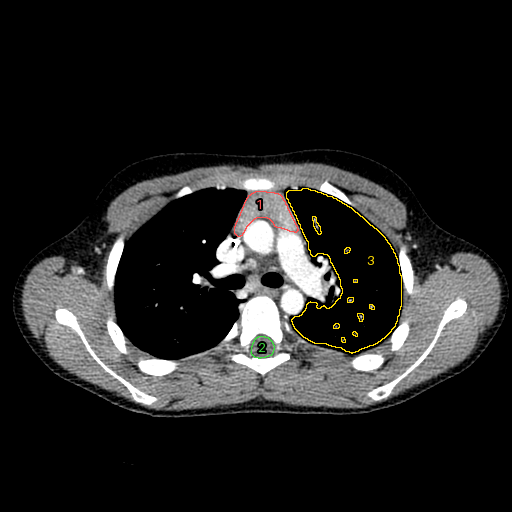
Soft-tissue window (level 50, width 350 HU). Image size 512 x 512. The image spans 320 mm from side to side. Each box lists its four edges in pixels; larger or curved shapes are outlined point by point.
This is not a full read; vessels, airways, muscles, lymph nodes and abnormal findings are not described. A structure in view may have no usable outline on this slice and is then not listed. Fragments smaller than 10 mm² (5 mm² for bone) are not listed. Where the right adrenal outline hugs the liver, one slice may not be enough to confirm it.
Axial CT image, boy, 11 years old, with intravenous and oral contrast.
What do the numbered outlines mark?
1: thymus
2: spinal canal
3: left lung
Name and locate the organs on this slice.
| Structure | Location |
|---|---|
| Spinal canal | outline (258, 336) (268, 337) (272, 341) (274, 349) (271, 355) (258, 358) (254, 357) (251, 354) (250, 352) (252, 343) (254, 339) |
| Right lung | outline (209, 188) (240, 190) (245, 196) (229, 230) (215, 248) (216, 262) (205, 272) (194, 271) (191, 283) (198, 290) (209, 292) (218, 287) (213, 283) (215, 280) (239, 275) (243, 284) (227, 290) (235, 297) (237, 316) (227, 332) (210, 347) (179, 357) (160, 357) (135, 344) (120, 325) (116, 309) (118, 267) (128, 243) (152, 219) (173, 202) |
| Left lung | outline (302, 188) (332, 196) (351, 207) (385, 237) (397, 258) (401, 275) (401, 306) (395, 326) (377, 343) (352, 353) (308, 340) (291, 321) (302, 313) (308, 302) (316, 302) (318, 308) (323, 305) (328, 308) (342, 292) (329, 257) (322, 253) (310, 254) (308, 242) (286, 198) (288, 190) |
| Thymus | outline (255, 191) (266, 191) (280, 194) (285, 201) (298, 230) (294, 232) (276, 227) (268, 218) (257, 217) (246, 227) (242, 235) (237, 236) (234, 233) (235, 223) (246, 198) |
| Esophagus | left=262, top=288, right=279, bottom=298 |
| Bones | outline (58, 309) (66, 309) (72, 313) (76, 318) (79, 328) (89, 347) (106, 367) (139, 391) (148, 396) (154, 397) (155, 400) (149, 404) (142, 401) (137, 401) (133, 397) (128, 388) (107, 371) (93, 357) (88, 351) (79, 334) (70, 326) (61, 324) (56, 319) (55, 313); outline (118, 241) (121, 241) (123, 246) (113, 275) (112, 284) (109, 286) (106, 278) (108, 259) (114, 245); outline (109, 321) (113, 322) (122, 333) (125, 347) (124, 353) (116, 347) (108, 332) (107, 323); outline (150, 359) (159, 359) (172, 362) (174, 364) (174, 367) (171, 371) (165, 374) (152, 375) (143, 371) (139, 366) (139, 363) (142, 360); left=179, top=187, right=190, bottom=195; left=226, top=324, right=237, bottom=339; outline (238, 354) (242, 354) (250, 359) (264, 359) (270, 357) (273, 358) (279, 354) (287, 354) (289, 355) (289, 358) (262, 374) (242, 363) (238, 363) (235, 361) (232, 358); outline (259, 296) (265, 296) (274, 303) (280, 323) (279, 328) (282, 334) (281, 340) (276, 342) (265, 333) (257, 333) (246, 346) (243, 346) (240, 341) (240, 336) (242, 333) (242, 314) (244, 307) (249, 301); outline (250, 179) (264, 179) (269, 181) (272, 184) (272, 186) (266, 189) (249, 189) (245, 187) (245, 182); left=320, top=182, right=349, bottom=202; outline (366, 354) (378, 355) (383, 359) (382, 362) (376, 368) (371, 370) (357, 369) (354, 366) (353, 361) (356, 358); outline (458, 299) (461, 299) (466, 303) (465, 311) (459, 317) (449, 320) (443, 326) (433, 346) (426, 356) (413, 369) (401, 378) (386, 396) (381, 397) (379, 399) (372, 398) (368, 394) (370, 392) (398, 378) (412, 366) (423, 354) (433, 341) (445, 311) (453, 302); outline (403, 323) (407, 324) (408, 333) (401, 346) (398, 349) (394, 350) (392, 349) (392, 335) (395, 330); outline (401, 251) (403, 251) (408, 259) (412, 270) (413, 284) (411, 293) (407, 290) (402, 276) (402, 269) (399, 257) |
| Skin surface | outline (313, 148) (352, 152) (384, 165) (409, 187) (438, 225) (484, 251) (499, 266) (510, 285) (510, 296) (501, 323) (485, 349) (464, 370) (402, 403) (365, 413) (229, 413) (158, 417) (124, 409) (65, 380) (29, 346) (13, 310) (14, 288) (20, 274) (41, 250) (82, 220) (104, 186) (126, 166) (168, 153) (277, 154) |